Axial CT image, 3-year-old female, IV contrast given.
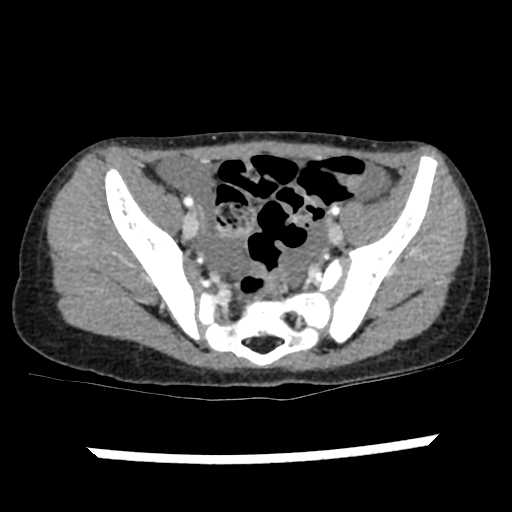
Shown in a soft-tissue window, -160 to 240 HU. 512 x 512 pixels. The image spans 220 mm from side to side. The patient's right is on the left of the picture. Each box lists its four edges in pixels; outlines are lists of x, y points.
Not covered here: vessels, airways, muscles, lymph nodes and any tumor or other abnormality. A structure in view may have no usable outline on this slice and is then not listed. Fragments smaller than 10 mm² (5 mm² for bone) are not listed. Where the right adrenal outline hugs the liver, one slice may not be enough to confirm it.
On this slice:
Large intestine: outline (251, 154) (281, 155) (298, 160) (348, 154) (367, 163) (355, 195) (331, 205) (325, 217) (310, 227) (306, 242) (283, 253) (279, 267) (269, 278) (267, 289) (255, 297) (244, 296) (239, 291) (240, 280) (251, 268) (244, 240) (219, 232) (212, 216) (216, 165) (226, 158) (245, 158). Bones at outline (111, 169) (120, 175) (133, 200) (152, 225) (167, 235) (180, 250) (182, 269) (193, 293) (194, 319) (199, 335) (197, 339) (179, 324) (115, 226) (105, 189) (105, 178); outline (310, 293) (320, 293) (328, 301) (330, 313) (323, 327) (309, 325) (305, 318) (293, 309) (284, 311) (279, 318) (296, 333) (307, 328) (314, 330) (317, 333) (315, 343) (263, 365) (232, 351) (213, 348) (205, 336) (210, 325) (204, 324) (199, 318) (202, 294) (217, 299) (213, 305) (213, 322) (221, 327) (231, 327) (242, 319) (248, 307) (256, 302) (284, 302) (297, 295) with a hole (260, 330) (278, 335) (285, 342) (263, 355) (240, 343) (242, 338) (256, 335); left=320, top=260, right=341, bottom=291; outline (423, 156) (436, 162) (423, 219) (383, 277) (357, 327) (343, 341) (337, 341) (329, 329) (334, 305) (344, 289) (352, 261) (349, 253) (376, 242) (393, 227) (406, 205). Skin surface: outline (234, 131) (301, 131) (373, 140) (409, 140) (429, 144) (444, 153) (460, 171) (477, 202) (490, 251) (486, 304) (467, 342) (443, 362) (398, 377) (347, 386) (264, 389) (125, 383) (60, 365) (30, 347) (18, 333) (12, 314) (20, 247) (36, 201) (60, 168) (84, 148) (110, 138).